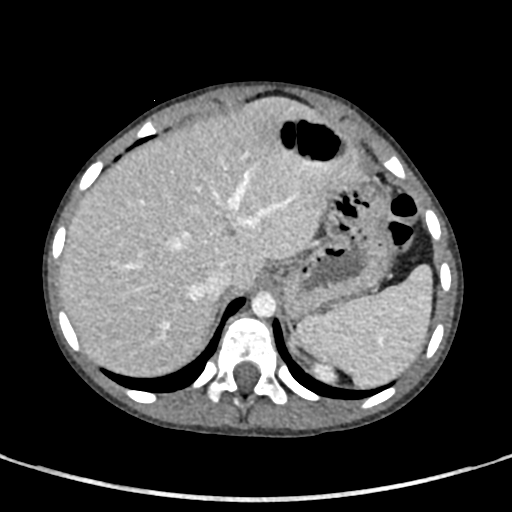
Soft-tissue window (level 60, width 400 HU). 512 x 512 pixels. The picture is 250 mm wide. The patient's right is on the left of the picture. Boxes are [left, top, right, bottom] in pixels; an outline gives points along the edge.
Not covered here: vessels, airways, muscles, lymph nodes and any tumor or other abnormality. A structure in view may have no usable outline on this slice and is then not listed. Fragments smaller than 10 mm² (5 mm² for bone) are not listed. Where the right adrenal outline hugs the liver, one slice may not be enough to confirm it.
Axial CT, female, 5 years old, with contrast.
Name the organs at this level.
Liver, right lung, right adrenal, vertebral canal, left lung, large bowel, stomach, left adrenal, spleen and left kidney.
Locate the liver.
Outline 271,97 302,104 325,119 303,116 282,119 275,134 284,150 306,162 320,165 338,159 349,143 357,153 357,167 368,180 333,184 327,190 323,214 309,242 291,255 267,259 248,287 235,285 232,272 227,268 216,269 208,274 205,282 189,287 190,299 199,301 207,296 211,301 211,311 197,349 186,363 153,376 122,373 97,363 85,351 74,329 61,289 66,238 83,198 108,169 136,148 181,128.
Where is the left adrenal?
Outline 286,320 289,321 295,335 322,358 324,363 306,350 296,345 294,346 296,349 310,362 308,363 302,360 291,351 288,345 290,331 286,323.
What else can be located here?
- Right lung: outline 216,333 218,334 218,339 213,352 206,359 201,372 184,387 180,387 178,389 176,388 172,391 147,391 145,389 127,387 119,383 110,375 114,374 117,376 124,376 126,378 135,378 138,380 153,380 155,378 163,378 171,374 175,374 199,357 208,347; [225, 299, 242, 315]
- Right adrenal: outline 214,309 216,311 214,320 200,347 211,314
- Vertebral canal: [233, 361, 259, 388]
- Left lung: outline 276,323 278,324 279,329 281,331 281,339 289,355 289,358 310,378 330,388 338,388 340,390 353,390 356,392 369,393 361,397 331,397 329,395 322,395 317,393 303,385 292,374 286,360 278,350 278,346 276,344 276,336 274,333
- Large bowel: [278, 118, 342, 163]; [383, 191, 418, 252]
- Stomach: outline 344,183 371,184 384,197 387,209 381,230 391,246 391,261 375,284 331,299 300,317 291,317 284,309 284,280 329,239 326,231 328,193 333,186
- Spleen: outline 420,265 428,266 431,272 427,334 415,359 393,379 359,388 354,385 350,374 328,361 299,336 297,324 301,319 350,300 377,294 401,283
- Left kidney: [311, 362, 337, 383]
- Bone: [52, 227, 65, 257]; [59, 312, 78, 350]; [80, 162, 102, 189]; [127, 390, 155, 403]; [138, 122, 155, 136]; [194, 362, 216, 387]; outline 244,317 261,322 269,332 271,346 276,355 273,377 285,394 286,400 283,403 276,403 269,395 255,392 254,388 262,374 259,366 249,359 244,359 233,367 232,376 236,385 233,391 221,390 216,401 210,397 210,386 217,381 218,358 223,339 230,325; outline 283,365 286,367 290,375 301,386 315,394 318,398 315,400 306,399 290,388 278,374 280,368; [362, 388, 394, 407]; [384, 156, 404, 177]; [425, 210, 440, 239]; [427, 325, 443, 357]; [440, 263, 450, 290]
- Body surface (skin): outline 235,81 278,81 310,86 340,96 359,107 404,150 451,226 463,274 461,311 453,340 425,387 402,407 381,419 352,429 293,438 232,437 161,427 124,411 94,390 73,369 54,337 44,301 42,260 50,223 74,177 97,150 148,110 193,90